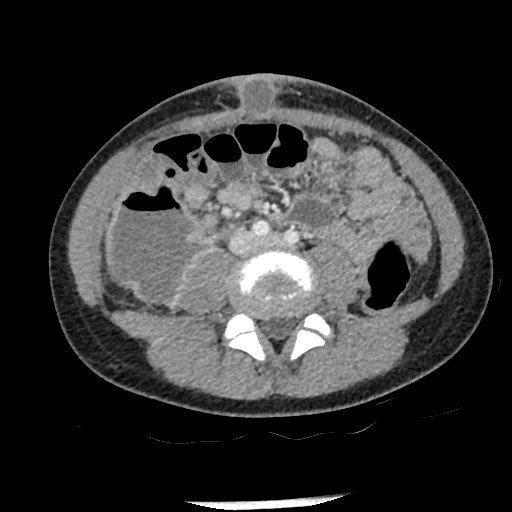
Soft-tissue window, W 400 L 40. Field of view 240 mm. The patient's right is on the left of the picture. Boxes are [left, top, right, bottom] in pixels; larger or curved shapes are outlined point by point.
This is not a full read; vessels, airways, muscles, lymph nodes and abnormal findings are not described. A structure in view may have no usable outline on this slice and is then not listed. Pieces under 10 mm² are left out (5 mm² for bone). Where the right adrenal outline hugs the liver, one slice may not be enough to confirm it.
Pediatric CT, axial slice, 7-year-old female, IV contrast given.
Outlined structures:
Small intestine: outline 239,121 292,122 300,125 309,138 325,135 343,150 363,142 382,151 392,169 414,189 429,214 433,240 426,261 419,264 397,237 387,236 372,250 359,277 351,256 337,243 316,239 293,223 277,225 273,217 304,189 301,175 288,180 264,178 264,193 248,210 208,200 201,209 217,215 221,227 213,236 205,232 192,213 184,192 189,187 213,186 216,183 218,171 203,150 204,141 211,134 231,132
Large intestine: outline 188,131 201,134 201,150 216,176 212,184 188,186 182,197 212,247 192,258 183,277 178,304 175,308 168,308 136,299 129,287 109,275 104,240 118,197 142,153 165,137; outline 390,238 396,239 405,250 411,265 412,279 405,293 390,313 379,316 368,315 361,308 361,300 365,292 366,267 379,245
Skeleton: outline 239,314 247,316 253,322 253,330 257,336 258,342 264,354 263,359 260,360 246,351 238,348 233,348 229,345 229,343 233,339 226,337 226,328 228,322 233,317; outline 271,252 288,254 304,261 309,269 310,288 305,290 301,285 298,284 296,280 278,268 274,271 270,270 260,275 254,282 249,292 243,292 240,287 240,281 243,279 244,275 241,271 242,269 253,258 263,256; outline 300,330 309,331 318,335 324,341 324,343 319,346 314,346 292,359 291,355 297,338 297,333; [304, 314, 329, 335]
Outer skin contour: outline 257,73 297,76 333,86 399,123 428,146 455,174 476,206 487,233 492,257 492,286 485,311 471,336 452,357 432,372 359,405 298,416 234,417 158,401 123,389 91,370 71,347 56,314 48,263 52,227 67,191 92,156 125,125 163,100 206,82